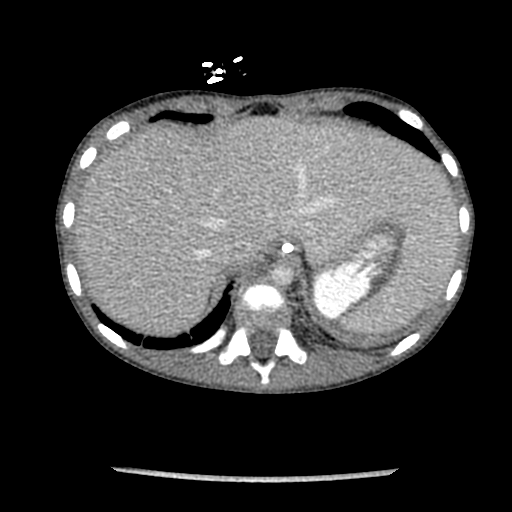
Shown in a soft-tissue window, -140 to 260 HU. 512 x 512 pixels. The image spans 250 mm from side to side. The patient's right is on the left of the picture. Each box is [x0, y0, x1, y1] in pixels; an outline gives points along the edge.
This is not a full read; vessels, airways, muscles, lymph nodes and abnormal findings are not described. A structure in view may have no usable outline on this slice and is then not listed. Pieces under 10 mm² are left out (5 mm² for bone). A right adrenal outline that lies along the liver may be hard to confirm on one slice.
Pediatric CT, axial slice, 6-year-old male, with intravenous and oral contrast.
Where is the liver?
Outline 328,114 369,124 430,157 443,170 453,202 404,226 374,224 334,256 318,263 311,261 298,236 280,234 256,262 230,272 206,312 190,327 173,335 136,331 117,322 96,305 85,287 78,264 76,218 88,180 102,158 118,143 153,122 195,126 254,116.
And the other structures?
Spinal canal: [248, 326, 278, 359]
Right lung: outline 103,317 117,326 120,326 132,332 140,338 139,341 134,342 123,337 108,326 102,319; outline 224,298 226,298 229,301 227,311 217,328 205,339 196,343 192,341 189,345 167,348 147,347 144,344 144,341 147,338 169,340 176,339 185,334 189,337 190,340 192,340 193,336 191,331 211,314; [164, 113, 208, 121]
Left lung: outline 357,102 368,102 370,104 380,106 412,128 418,130 432,146 436,152 437,157 432,157 407,140 391,133 378,123 359,115 352,115 345,111 347,106
Esophagus: [274, 238, 300, 260]
Spleen: outline 453,206 457,217 455,260 445,287 431,310 414,324 393,333 363,335 341,328 338,324 369,301 390,278 410,230
Stomach: outline 376,226 395,227 402,235 401,247 393,267 381,285 359,306 335,321 326,321 312,307 308,276
Skeleton: [63, 202, 74, 226]; [67, 264, 80, 295]; [80, 147, 96, 168]; [98, 324, 125, 347]; [107, 121, 129, 139]; [193, 330, 224, 352]; outline 239,330 243,330 245,334 250,349 249,353 246,355 239,354 235,356 230,363 221,363 219,356 227,351 228,345 232,337; [244, 285, 282, 308]; [252, 362, 273, 383]; outline 284,329 291,334 297,347 305,353 306,358 303,363 294,361 287,354 276,354 275,348 277,341 280,332; [392, 334, 419, 355]; [400, 110, 421, 127]; [442, 153, 457, 175]; [446, 270, 461, 299]; [459, 207, 469, 232]
Outer skin contour: outline 200,88 235,95 353,88 398,100 421,117 455,157 471,197 475,220 469,267 461,294 445,322 424,347 394,367 350,385 309,393 268,395 208,389 165,379 121,359 92,334 64,286 56,243 56,204 72,155 90,129 119,108 164,92